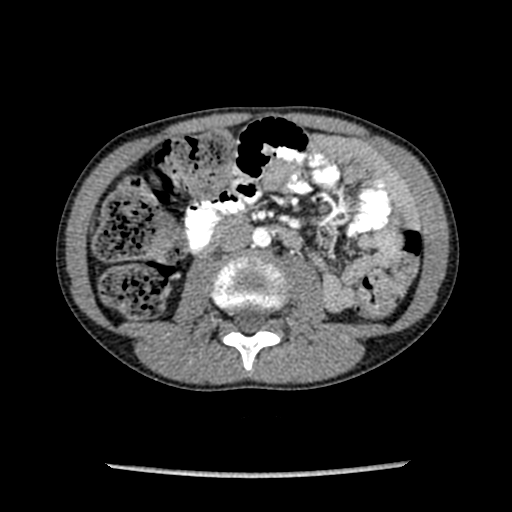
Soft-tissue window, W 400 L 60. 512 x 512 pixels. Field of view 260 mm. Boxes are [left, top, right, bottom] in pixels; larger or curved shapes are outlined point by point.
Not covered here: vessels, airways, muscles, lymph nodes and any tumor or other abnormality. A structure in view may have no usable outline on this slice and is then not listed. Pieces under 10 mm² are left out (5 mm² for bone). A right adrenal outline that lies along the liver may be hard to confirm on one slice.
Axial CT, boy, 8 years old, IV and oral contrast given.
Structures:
- Large intestine: outline 221,124 236,125 227,175 216,197 196,198 185,209 184,258 164,312 152,319 129,318 110,312 97,296 99,280 93,254 93,235 107,196 121,177 165,144 191,132; outline 406,227 416,231 423,240 423,253 411,285 390,308 376,313 365,313 360,308 356,297 358,278 364,268 381,254
- Small intestine: outline 266,113 282,114 311,131 332,132 369,147 401,177 411,195 417,223 402,227 361,265 352,285 354,307 349,312 335,311 327,303 321,281 324,274 341,273 350,260 362,253 348,238 348,224 358,205 358,191 351,182 320,189 308,196 278,194 264,197 244,211 226,218 198,251 192,253 190,250 187,240 190,205 213,201 223,194 242,127 250,118
- Bones: outline 230,265 233,268 233,274 229,276 229,283 224,289 228,297 235,297 239,295 244,297 258,296 268,303 273,301 272,303 269,306 264,306 260,301 259,302 254,298 251,300 246,298 240,303 230,303 225,306 222,306 217,303 214,296 220,293 220,290 223,286 221,283 217,282 223,270 225,268 228,269; outline 261,331 271,332 275,334 279,338 279,340 277,343 273,345 268,345 260,348 253,358 251,368 246,369 242,360 242,355 239,350 235,346 228,345 225,343 223,339 231,332 238,332 245,337 251,337
- Skin surface: outline 296,106 331,108 373,122 410,142 433,166 451,204 459,249 455,282 438,317 410,346 378,367 345,381 312,389 183,389 151,379 115,358 90,336 71,311 56,269 60,219 66,200 85,166 117,135 163,118 218,107 271,110